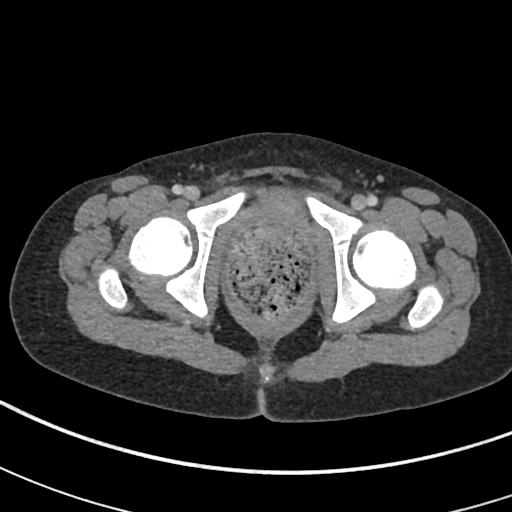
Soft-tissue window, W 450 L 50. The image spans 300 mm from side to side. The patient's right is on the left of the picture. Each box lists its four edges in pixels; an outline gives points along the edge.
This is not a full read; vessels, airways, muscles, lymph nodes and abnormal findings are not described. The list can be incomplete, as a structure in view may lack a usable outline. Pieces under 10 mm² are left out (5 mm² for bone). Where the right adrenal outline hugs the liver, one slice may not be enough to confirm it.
Axial CT image, female aged 10, with contrast.
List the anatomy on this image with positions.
[{"structure": "rectum", "location": ["outline (260, 219) (282, 220) (304, 230) (312, 243) (317, 263) (315, 286) (304, 309) (290, 321) (273, 326) (254, 323) (242, 316) (228, 297) (224, 279) (226, 255) (234, 234) (244, 223)"]},
{"structure": "right proximal femur", "location": ["outline (108, 269) (113, 270) (117, 273) (117, 277) (126, 296) (126, 302) (124, 306) (119, 308) (110, 305) (102, 296) (99, 288) (99, 278) (101, 274)", "outline (160, 217) (172, 218) (181, 223) (187, 229) (191, 241) (191, 256) (188, 261) (180, 270) (166, 276) (139, 272) (128, 259) (130, 246) (138, 231) (147, 222)"]},
{"structure": "left proximal femur", "location": ["outline (377, 230) (389, 231) (397, 235) (406, 244) (416, 268) (415, 279) (410, 284) (401, 288) (378, 288) (367, 284) (357, 274) (352, 259) (356, 246) (363, 236)", "outline (429, 284) (433, 284) (435, 286) (443, 299) (443, 304) (435, 315) (426, 324) (414, 328) (409, 323) (408, 313) (418, 297) (419, 290) (422, 287)"]},
{"structure": "other bones", "location": ["outline (240, 192) (244, 194) (244, 197) (237, 211) (227, 221) (217, 225) (213, 233) (203, 281) (203, 298) (207, 313) (200, 317) (191, 312) (166, 290) (167, 283) (190, 269) (197, 258) (198, 232) (187, 213) (195, 208) (221, 201)", "outline (309, 197) (359, 220) (362, 224) (349, 240) (347, 266) (351, 276) (369, 290) (375, 300) (344, 322) (340, 323) (332, 318) (337, 301) (337, 279) (332, 235) (312, 215) (307, 202)"]},
{"structure": "skin surface", "location": ["outline (257, 132) (314, 136) (387, 160) (434, 180) (484, 212) (510, 244) (510, 375) (473, 393) (426, 407) (346, 421) (286, 425) (258, 418) (203, 419) (167, 413) (71, 381) (41, 366) (27, 354) (10, 316) (10, 283) (32, 228) (61, 195) (83, 182) (153, 156)"]}]